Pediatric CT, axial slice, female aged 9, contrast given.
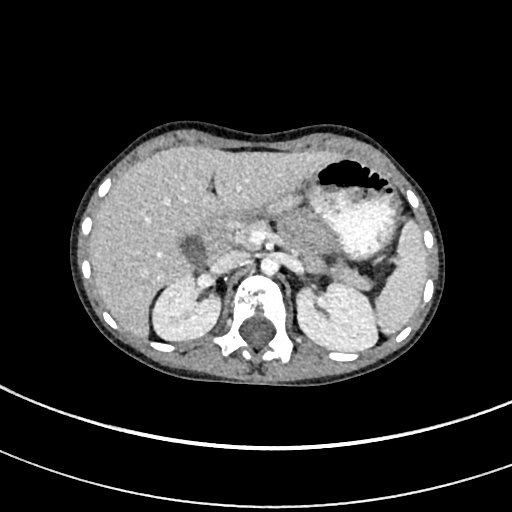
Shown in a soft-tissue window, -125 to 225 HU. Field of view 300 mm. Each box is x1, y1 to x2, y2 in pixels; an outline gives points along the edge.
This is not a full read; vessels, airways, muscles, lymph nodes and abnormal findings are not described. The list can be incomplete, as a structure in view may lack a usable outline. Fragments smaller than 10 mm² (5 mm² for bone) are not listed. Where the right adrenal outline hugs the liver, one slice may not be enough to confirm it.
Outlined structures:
The liver is at outline [179, 146, 200, 146, 231, 153, 325, 151, 340, 154, 317, 166, 292, 189, 264, 205, 219, 217, 195, 232, 182, 233, 175, 241, 175, 248, 193, 272, 156, 291, 148, 306, 148, 335, 143, 338, 125, 329, 104, 303, 91, 264, 90, 237, 100, 207, 118, 179, 142, 160]; 69.8 cm². Right kidney: outline [190, 277, 193, 277, 199, 290, 199, 295, 195, 300, 197, 302, 205, 299, 211, 293, 215, 293, 219, 297, 221, 305, 218, 317, 214, 325, 202, 335, 185, 340, 164, 339, 154, 328, 152, 320, 154, 304, 171, 284]; 10.8 cm². Gallbladder: x1=177 y1=234 x2=208 y2=267; 2.6 cm². Duodenum at outline [249, 212, 253, 213, 255, 219, 248, 221, 237, 229, 233, 234, 235, 245, 210, 263, 210, 251, 208, 246, 206, 242, 197, 234, 220, 219, 239, 216]; 4.3 cm². The pancreas is at outline [258, 220, 267, 222, 271, 226, 272, 231, 265, 230, 262, 228, 253, 229, 248, 235, 249, 241, 253, 244, 261, 246, 261, 248, 256, 251, 247, 250, 238, 243, 236, 239, 236, 234, 251, 222]; outline [339, 261, 346, 262, 372, 280, 373, 287, 368, 291, 363, 291, 343, 281, 332, 278, 330, 276, 330, 268, 334, 263]; 4.5 cm². The spinal canal is at x1=240 y1=316 x2=275 y2=345. The stomach is at outline [343, 156, 359, 158, 386, 175, 394, 184, 401, 205, 399, 223, 391, 243, 361, 261, 343, 253, 336, 233, 306, 204, 269, 219, 261, 219, 254, 213, 300, 186, 323, 164]; 27.0 cm². Small intestine: outline [304, 206, 331, 230, 339, 248, 340, 256, 338, 259, 328, 255, 325, 257, 327, 269, 319, 276, 308, 272, 303, 262, 283, 241, 276, 229, 276, 220, 280, 216]; 9.2 cm². Left kidney: outline [332, 282, 340, 282, 354, 288, 369, 301, 377, 330, 377, 340, 371, 347, 355, 352, 327, 349, 314, 342, 300, 328, 297, 320, 298, 292, 309, 287, 321, 296]; 15.2 cm². Spleen: outline [410, 219, 413, 219, 419, 230, 425, 251, 426, 272, 423, 288, 419, 303, 408, 321, 395, 333, 386, 335, 378, 325, 374, 301, 396, 265, 394, 260, 400, 232, 405, 222]; 12.4 cm². The bones are at x1=82 y1=218 x2=92 y2=234; x1=82 y1=261 x2=90 y2=277; x1=98 y1=179 x2=110 y2=196; x1=103 y1=312 x2=116 y2=328; x1=151 y1=342 x2=173 y2=351; outline [250, 276, 268, 278, 279, 289, 285, 311, 285, 333, 291, 342, 289, 358, 285, 362, 279, 356, 271, 359, 263, 358, 267, 351, 272, 352, 274, 350, 269, 343, 276, 334, 276, 328, 273, 322, 262, 312, 254, 313, 240, 324, 237, 330, 246, 343, 244, 346, 224, 355, 222, 347, 214, 340, 224, 336, 230, 330, 234, 320, 236, 293, 241, 283]; x1=243 y1=352 x2=250 y2=358; x1=329 y1=352 x2=357 y2=361; x1=396 y1=327 x2=410 y2=341; x1=407 y1=190 x2=418 y2=207; x1=423 y1=280 x2=433 y2=301; x1=424 y1=231 x2=433 y2=247. Skin surface at outline [180, 120, 208, 122, 255, 133, 335, 124, 353, 128, 377, 142, 426, 195, 443, 241, 443, 289, 435, 313, 420, 337, 400, 356, 373, 371, 335, 383, 301, 387, 184, 379, 145, 365, 107, 339, 88, 315, 74, 285, 70, 264, 74, 216, 91, 182, 127, 146, 156, 126].